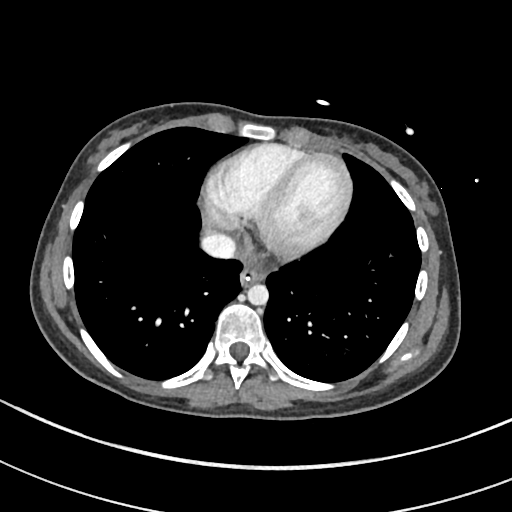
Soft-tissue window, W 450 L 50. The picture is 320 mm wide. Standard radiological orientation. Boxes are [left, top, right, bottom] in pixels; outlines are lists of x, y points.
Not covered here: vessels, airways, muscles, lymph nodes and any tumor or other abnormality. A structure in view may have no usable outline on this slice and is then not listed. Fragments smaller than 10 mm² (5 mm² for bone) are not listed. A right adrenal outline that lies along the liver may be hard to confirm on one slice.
Axial CT, female, 16 years old, contrast given.
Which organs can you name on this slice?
Spinal canal, right lung, left lung, heart, esophagus, right breast and left breast.
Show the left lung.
Outline 346,155 377,172 407,209 413,221 421,262 411,306 380,354 351,377 339,381 318,381 293,371 274,350 264,327 264,313 270,298 266,279 273,272 323,247 346,221 354,195 354,181 344,159.
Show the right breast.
Outline 148,117 151,118 151,121 147,127 142,131 117,144 93,162 89,164 85,163 88,153 92,147 105,134 125,124.
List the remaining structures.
- Spinal canal: [229, 341, 249, 360]
- Right lung: outline 173,128 199,128 235,136 243,141 207,168 194,202 200,220 197,247 211,258 236,260 241,265 239,291 220,309 205,350 187,370 164,379 149,379 112,361 84,324 74,289 72,245 84,213 86,197 95,180 133,146 with a hole 158,316 162,323 156,328 153,322
- Heart: outline 259,142 278,142 335,154 343,160 351,182 351,196 345,214 328,237 314,248 284,262 273,261 236,244 230,235 208,233 203,226 198,203 211,168 225,156
- Esophagus: [240, 268, 261, 288]
- Left breast: outline 339,132 373,141 391,150 407,161 430,187 439,204 439,214 437,216 429,214 404,181 374,158 338,139 336,134
- Skeleton: [63, 257, 73, 288]; [69, 202, 83, 229]; outline 81,330 84,330 88,334 110,365 120,374 120,377 114,375 107,370 95,358 85,344 80,332; outline 125,144 129,144 128,147 109,165 101,170 97,168 100,162 109,153; outline 239,304 255,312 264,338 276,357 289,370 303,378 329,384 332,387 325,390 308,390 294,386 278,375 260,351 259,355 265,365 250,363 246,375 236,388 231,374 231,365 216,363 219,352 215,346 213,358 202,377 183,386 164,387 162,384 165,381 190,370 203,357 211,342 215,344 221,314 226,308 with a hole 235,341 244,341 250,347 250,352 244,360 246,366 244,369 232,365 236,362 229,354 229,346; [242, 124, 273, 139]; outline 405,323 407,324 407,331 404,338 386,359 380,361 389,344 402,325; outline 392,181 399,184 408,193 414,203 414,209 410,209 402,201 393,188 391,184; [415, 271, 427, 299]; [417, 227, 428, 251]
- Outer skin contour: outline 174,102 211,102 270,117 307,116 347,122 394,142 425,169 445,207 461,294 461,327 457,345 447,364 432,379 396,401 343,417 296,421 243,416 197,419 131,403 77,373 52,348 38,326 30,302 34,254 52,203 76,157 103,128 137,110